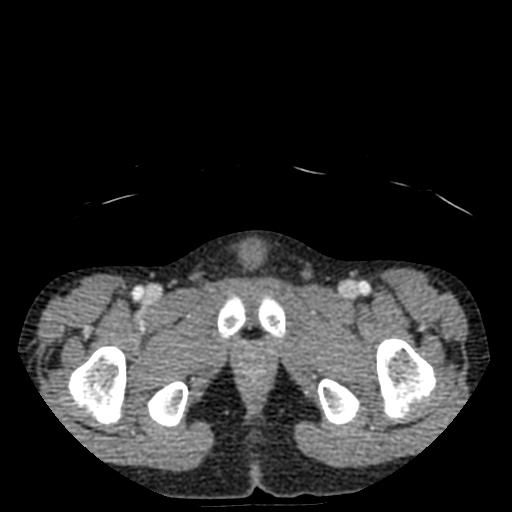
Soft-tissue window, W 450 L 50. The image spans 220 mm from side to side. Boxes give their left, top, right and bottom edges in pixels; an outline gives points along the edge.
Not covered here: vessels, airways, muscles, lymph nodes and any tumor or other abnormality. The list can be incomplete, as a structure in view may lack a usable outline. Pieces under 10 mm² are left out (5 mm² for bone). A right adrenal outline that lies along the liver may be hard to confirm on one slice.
Axial CT, 5-year-old boy, with intravenous and oral contrast.
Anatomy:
- Prostate gland: left=242, top=344, right=271, bottom=364
- Upper right femur: outline (104, 346) (113, 346) (119, 349) (125, 360) (121, 415) (113, 423) (102, 423) (89, 412) (80, 408) (68, 387) (72, 373) (85, 363) (96, 350)
- Upper left femur: outline (389, 339) (405, 342) (431, 366) (435, 378) (429, 395) (413, 402) (407, 414) (397, 418) (390, 417) (384, 411) (385, 402) (377, 370) (378, 348)
- Remaining bones: left=133, top=287, right=143, bottom=298; outline (175, 381) (182, 382) (186, 386) (188, 392) (182, 416) (175, 425) (162, 425) (151, 417) (148, 408) (148, 402) (157, 392) with a hole (177, 389) (181, 389) (183, 391) (183, 396) (180, 403) (177, 406) (178, 409) (175, 413) (172, 408) (167, 408) (166, 406) (169, 404) (171, 397); outline (234, 297) (238, 298) (243, 306) (245, 320) (236, 331) (227, 337) (224, 337) (218, 328) (218, 317) (220, 311) (225, 304); outline (265, 298) (273, 300) (283, 311) (285, 318) (285, 330) (281, 336) (274, 335) (268, 331) (260, 321) (259, 309) (262, 304) (262, 301); outline (324, 379) (332, 380) (344, 387) (358, 401) (358, 408) (355, 415) (349, 421) (345, 423) (336, 424) (331, 422) (326, 417) (318, 393) (318, 386) (320, 382) with a hole (324, 386) (328, 387) (339, 398) (335, 403) (338, 406) (337, 408) (331, 409) (328, 407) (328, 403) (323, 396) (322, 388); left=359, top=282, right=368, bottom=292
- Body surface (skin): outline (252, 230) (283, 234) (337, 258) (401, 260) (439, 268) (465, 286) (479, 310) (486, 335) (487, 358) (469, 396) (424, 448) (393, 471) (361, 488) (338, 495) (300, 498) (255, 495) (225, 500) (181, 498) (162, 493) (118, 471) (86, 447) (55, 414) (26, 367) (20, 348) (25, 318) (39, 293) (56, 278) (98, 266) (162, 264) (215, 238)